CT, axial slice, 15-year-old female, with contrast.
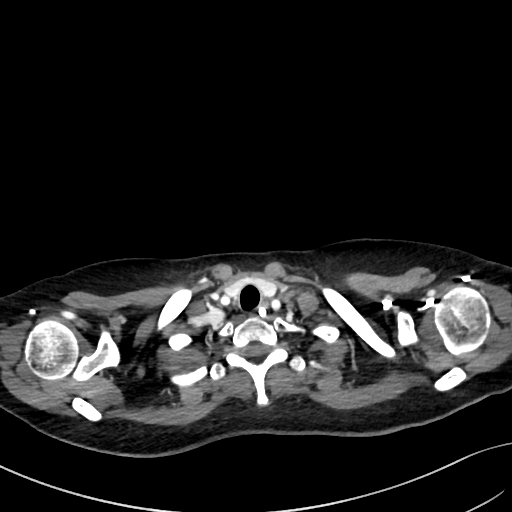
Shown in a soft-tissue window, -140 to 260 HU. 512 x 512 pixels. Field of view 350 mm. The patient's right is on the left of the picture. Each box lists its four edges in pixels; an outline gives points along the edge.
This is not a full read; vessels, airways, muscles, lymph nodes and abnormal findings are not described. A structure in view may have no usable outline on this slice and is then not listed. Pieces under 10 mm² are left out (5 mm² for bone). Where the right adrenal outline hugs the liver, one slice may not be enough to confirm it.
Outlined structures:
Vertebral canal: left=240, top=341, right=270, bottom=358. Esophagus: left=254, top=301, right=274, bottom=320. The bone is at left=23, top=321, right=77, bottom=380; outline (77, 397) (81, 398) (90, 404) (99, 412) (101, 416) (96, 420) (91, 420) (78, 412) (72, 405) (73, 400); outline (103, 332) (107, 332) (109, 334) (117, 348) (119, 354) (119, 360) (117, 364) (103, 367) (86, 380) (77, 380) (73, 375) (78, 364) (84, 356) (90, 356) (96, 350) (98, 342); outline (180, 289) (186, 289) (191, 292) (191, 295) (186, 306) (171, 321) (161, 328) (159, 328) (158, 321) (161, 311) (171, 296); left=169, top=333, right=190, bottom=350; outline (203, 366) (206, 369) (206, 373) (201, 378) (189, 385) (180, 385) (174, 382) (172, 379) (175, 376) (180, 376) (193, 372); left=210, top=362, right=223, bottom=379; outline (278, 317) (299, 329) (287, 330) (281, 323) (277, 322) (277, 329) (273, 329) (276, 335) (274, 345) (266, 344) (256, 336) (255, 338) (251, 338) (245, 345) (237, 347) (233, 342) (233, 332) (227, 335) (220, 334) (220, 331) (229, 322) (235, 329) (248, 319) (256, 318) (273, 327) (274, 321); outline (276, 349) (285, 350) (287, 356) (283, 361) (279, 361) (272, 364) (267, 369) (264, 376) (264, 392) (267, 398) (267, 402) (261, 404) (258, 402) (257, 390) (250, 373) (241, 366) (232, 366) (226, 359) (226, 356) (229, 353) (234, 353) (243, 358) (247, 362) (257, 366) (263, 363) (266, 358); left=291, top=358, right=305, bottom=370; left=313, top=325, right=338, bottom=342; outline (325, 288) (329, 288) (341, 295) (366, 321) (375, 334) (393, 349) (394, 354) (392, 356) (385, 356) (367, 343) (332, 307) (324, 295) (323, 290); left=398, top=312, right=416, bottom=345; outline (455, 288) (469, 288) (476, 291) (484, 300) (489, 311) (489, 325) (485, 339) (475, 348) (458, 354) (452, 353) (446, 347) (435, 321) (435, 313) (442, 298); outline (455, 367) (461, 369) (465, 374) (465, 377) (460, 382) (448, 389) (438, 389) (435, 386) (435, 383). Body surface (skin) at outline (358, 238) (409, 240) (447, 246) (511, 267) (510, 391) (492, 395) (430, 423) (382, 435) (239, 435) (159, 457) (111, 455) (71, 445) (36, 430) (0, 408) (1, 296) (39, 280) (107, 260) (304, 250).